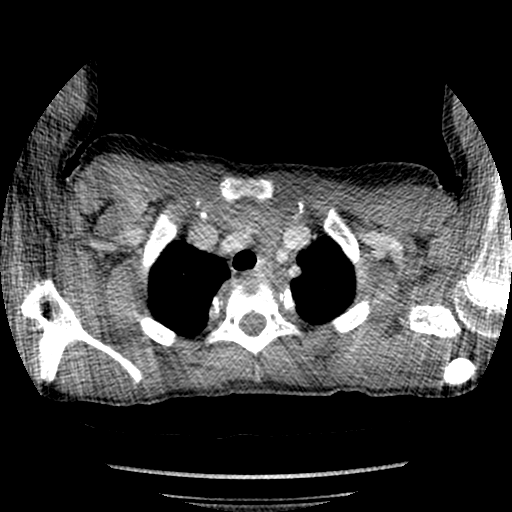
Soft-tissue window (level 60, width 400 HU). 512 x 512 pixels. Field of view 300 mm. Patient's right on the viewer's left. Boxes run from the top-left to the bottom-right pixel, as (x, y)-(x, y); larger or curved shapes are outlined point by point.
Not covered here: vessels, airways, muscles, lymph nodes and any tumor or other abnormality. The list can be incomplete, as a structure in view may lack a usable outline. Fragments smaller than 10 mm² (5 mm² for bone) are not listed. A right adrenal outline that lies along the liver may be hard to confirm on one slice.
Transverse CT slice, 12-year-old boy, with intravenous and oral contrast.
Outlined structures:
- Spinal canal: (239, 310)-(267, 336)
- Right lung: outline (175, 242) (182, 242) (200, 252) (220, 258) (229, 272) (211, 297) (205, 324) (193, 335) (184, 335) (164, 324) (150, 306) (150, 273) (162, 253)
- Left lung: outline (320, 238) (328, 238) (334, 242) (350, 264) (353, 270) (353, 295) (350, 302) (336, 315) (323, 320) (310, 321) (304, 318) (297, 308) (292, 293) (292, 282) (302, 274) (298, 256)
- Esophagus: (255, 259)-(272, 275)
- Bones: outline (47, 280) (50, 280) (55, 290) (73, 311) (84, 331) (118, 353) (139, 371) (141, 378) (138, 381) (116, 359) (83, 340) (74, 340) (64, 347) (51, 380) (40, 377) (39, 342) (44, 329) (37, 327) (39, 322) (35, 318) (24, 316) (20, 306) (25, 295) (36, 286) (35, 283) (42, 286); outline (145, 317) (152, 319) (170, 330) (174, 334) (173, 341) (169, 345) (164, 345) (146, 334) (140, 322) (140, 320); outline (162, 214) (168, 217) (168, 220) (175, 226) (176, 231) (174, 236) (164, 245) (146, 269) (142, 263) (144, 249) (150, 239) (150, 236) (157, 221); outline (261, 283) (267, 286) (273, 296) (278, 313) (286, 322) (293, 325) (298, 333) (278, 335) (255, 353) (231, 340) (210, 342) (209, 338) (212, 333) (226, 318) (226, 307) (235, 285) (240, 285) (245, 294) (252, 295) (256, 293) with a hole (252, 309) (262, 314) (266, 319) (266, 326) (255, 337) (246, 335) (238, 327) (241, 317); (213, 298)-(220, 313); (222, 177)-(271, 200); (284, 291)-(291, 304); outline (332, 210) (343, 221) (354, 237) (354, 241) (359, 250) (359, 259) (356, 262) (354, 262) (351, 258) (346, 255) (344, 248) (324, 228) (324, 221); outline (362, 301) (366, 301) (369, 307) (369, 312) (366, 318) (361, 323) (346, 332) (339, 331) (333, 322); (409, 305)-(459, 337); (443, 357)-(475, 383); (454, 298)-(458, 303); outline (457, 305) (458, 308) (463, 312) (463, 317) (467, 321) (468, 320) (470, 324) (475, 328) (473, 330) (470, 326) (468, 327) (460, 318) (456, 310); outline (495, 182) (500, 184) (505, 200) (508, 238) (511, 246) (508, 291) (503, 313) (493, 309) (488, 313) (486, 306) (473, 304) (465, 295) (464, 289) (458, 285) (461, 280) (466, 279) (482, 251) (493, 203); (478, 330)-(498, 337)
- Skin surface: outline (84, 68) (92, 68) (97, 77) (95, 124) (102, 133) (142, 136) (186, 150) (252, 163) (337, 166) (377, 161) (410, 162) (426, 167) (449, 185) (454, 182) (455, 173) (442, 133) (442, 111) (449, 98) (456, 100) (473, 121) (489, 151) (510, 211) (510, 301) (491, 355) (476, 383) (465, 393) (447, 398) (377, 397) (350, 391) (324, 396) (246, 393) (111, 406) (57, 401) (44, 395) (22, 360) (1, 299) (1, 212) (19, 159) (38, 121) (67, 83)